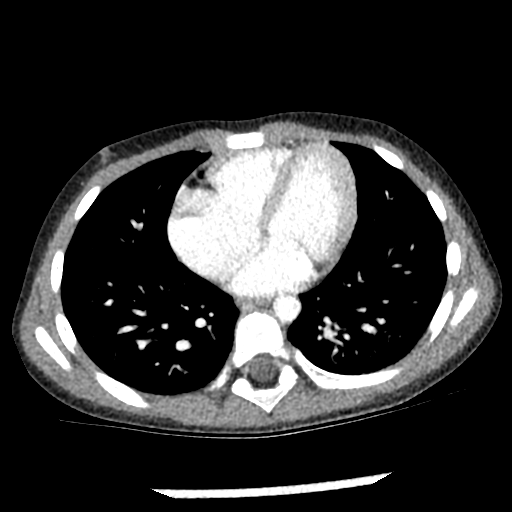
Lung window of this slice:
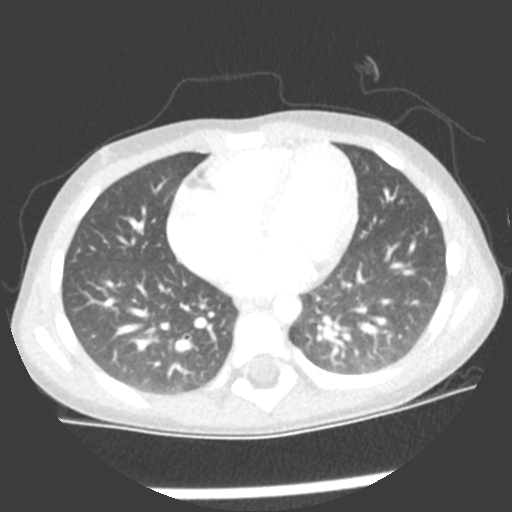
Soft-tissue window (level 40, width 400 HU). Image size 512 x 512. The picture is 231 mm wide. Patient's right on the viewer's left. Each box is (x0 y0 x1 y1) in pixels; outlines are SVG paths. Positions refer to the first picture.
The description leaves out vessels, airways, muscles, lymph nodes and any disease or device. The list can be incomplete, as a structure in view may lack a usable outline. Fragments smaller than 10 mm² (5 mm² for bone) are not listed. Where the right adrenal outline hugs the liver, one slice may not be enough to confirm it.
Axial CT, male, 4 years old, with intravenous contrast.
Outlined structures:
- Right lung: outline M179 152H198L206 157L182 179L175 191L165 223L167 243L180 264L231 299L237 316L233 322L231 346L219 370L194 389L184 391L178 387L162 392L141 389L117 379L86 352L64 310L62 277L64 258L74 233L95 200L123 176Z with a hole M129 217L144 220L142 234L131 226Z with a hole M108 297L116 300L113 304L115 310L89 301L90 298L104 301Z with a hole M131 307L147 309L148 316H135L129 311Z with a hole M200 315L212 325L215 341L207 330L193 325L194 319Z with a hole M126 323H139L141 326L117 336L116 330Z with a hole M152 326L156 328L153 334L159 340L139 352L130 340L145 337V330Z with a hole M182 336L189 337L194 346L185 352H176L173 342Z with a hole M175 361L191 373L184 376L174 370L168 377L167 370Z
- Heart: outline M303 143L335 148L347 160L354 177L353 227L326 275L311 287L296 293L238 295L223 290L184 264L170 243L168 224L176 196L188 177L210 158L223 152Z
- Esophagus: (237 296 273 311)
- Vertebral canal: outline M258 354H267L275 359L277 372L269 381H257L252 378L249 373L250 361L254 356Z
- Left lung: outline M340 143L366 148L404 174L427 199L445 243V282L437 306L415 342L394 361L370 368L362 363L355 373H343L315 364L288 338L290 327L302 313L301 296L318 287L330 275L346 251L358 221L356 175L347 155L339 147Z with a hole M395 261H400L406 269L414 272L405 276L399 269L391 268Z with a hole M325 313L348 327L352 337L345 343L346 355L334 357L342 362L336 366L329 359L331 345L315 339L316 326Z with a hole M376 315L387 320L380 328L392 334L389 343L384 334L379 333L375 340L357 325L361 321L373 323L371 318Z
- Bone: outline M38 327H41L45 330L68 362L69 368H63L43 348L36 337L35 331Z; (50 251 63 291); (55 314 75 352); (74 186 99 219); outline M97 372L104 374L125 385L135 392L147 405L144 407H138L127 404L118 399L99 383L96 378Z; (213 369 226 387); outline M251 132H260L263 135V142L261 145L256 147L236 149L228 147L226 139L229 136L234 134H245Z; outline M286 365L291 367L297 377L295 379L294 384L269 411H266L259 405L232 391L233 384L236 380L240 378L246 380L254 391L274 389L279 385V377L282 368Z; outline M254 312L261 314L265 313L276 321L281 332V346L286 352L288 356L287 358L264 351L256 353L239 366L234 363L233 357L236 351V331L238 324L242 318Z; outline M296 351H298L314 366L333 374L359 376L396 369L398 370V372L383 382L368 386L346 389L325 388L318 385L298 363L295 357Z; (374 146 402 167); (427 190 446 220); outline M449 291L452 293L453 297L450 312L438 334L432 340H430L432 335L430 324L442 299Z; (446 242 461 274); (450 288 477 325)
- Body surface (skin): outline M295 111L342 114L387 125L425 150L454 182L475 217L501 285L497 315L472 353L440 381L399 405L337 423L280 434H190L127 425L84 414L45 390L33 377L21 355L14 334V315L38 233L54 201L72 176L107 146L150 130L183 122L239 120Z